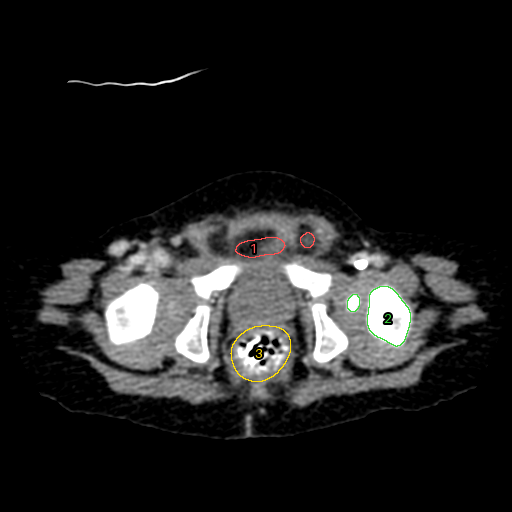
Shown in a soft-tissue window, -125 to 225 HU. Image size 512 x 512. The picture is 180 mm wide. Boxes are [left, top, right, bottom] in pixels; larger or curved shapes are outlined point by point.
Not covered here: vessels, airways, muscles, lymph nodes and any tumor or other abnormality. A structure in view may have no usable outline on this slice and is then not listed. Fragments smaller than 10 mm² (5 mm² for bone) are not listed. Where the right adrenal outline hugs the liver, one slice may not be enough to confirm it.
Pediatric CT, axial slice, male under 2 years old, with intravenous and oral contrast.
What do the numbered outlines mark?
1: small bowel
2: head of the left femur
3: rectum
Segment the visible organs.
Head of the right femur: outline 140,284 148,285 157,294 151,327 147,334 141,337 123,343 114,343 110,338 108,330 107,308 119,297
Bladder: outline 259,269 271,270 280,275 287,283 293,299 293,312 287,320 242,323 233,320 231,317 229,299 234,287 246,274
Rectum: outline 261,325 276,326 283,329 290,339 290,352 283,366 273,376 262,381 251,381 240,376 235,370 231,360 231,347 236,338 245,330
Small bowel: [235, 237, 285, 257]; [300, 232, 314, 247]
Head of the left femur: [347, 294, 359, 311]; outline 379,286 388,286 392,288 408,307 410,312 410,322 405,339 397,346 374,335 367,325 369,294 373,289
Remaining bones: outline 198,306 207,306 209,308 209,316 206,328 206,345 209,355 207,359 203,362 194,361 187,357 179,352 175,345 176,338 196,314 196,309; outline 226,265 235,266 238,269 229,284 223,289 212,290 207,298 204,298 199,295 196,292 192,280 196,277 205,276 219,267; outline 292,264 301,266 318,274 329,275 330,284 327,290 322,294 314,297 308,289 298,287 295,285 291,281 286,269 286,266; outline 314,304 323,304 325,306 326,315 347,339 346,347 324,362 319,362 313,356 316,346 316,327 312,312 312,306
Body surface (skin): outline 250,170 286,172 317,184 337,195 380,230 440,234 487,244 509,254 509,288 501,326 485,368 473,388 416,411 388,409 289,437 234,440 169,433 124,419 75,413 44,396 28,372 12,333 2,285 1,249 21,238 40,234 91,238 119,222 156,210 213,180